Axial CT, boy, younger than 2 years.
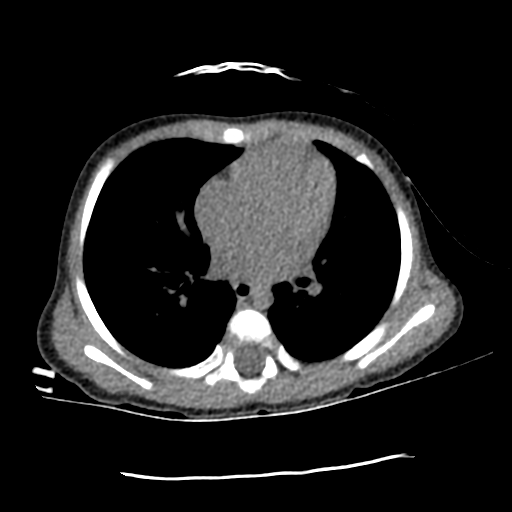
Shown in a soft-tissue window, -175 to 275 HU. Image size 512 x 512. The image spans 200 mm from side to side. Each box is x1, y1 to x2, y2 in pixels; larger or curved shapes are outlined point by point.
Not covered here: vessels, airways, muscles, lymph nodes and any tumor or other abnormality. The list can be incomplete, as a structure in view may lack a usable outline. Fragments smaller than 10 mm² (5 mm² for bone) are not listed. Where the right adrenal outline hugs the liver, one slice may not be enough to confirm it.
Anatomy:
[{"structure": "spinal canal", "location": ["x1=234 y1=344 x2=264 y2=373"]},
{"structure": "right lung", "location": ["outline [177, 138, 232, 146, 241, 151, 201, 184, 193, 200, 193, 219, 201, 243, 209, 252, 207, 268, 199, 274, 185, 269, 182, 273, 184, 279, 175, 287, 161, 287, 166, 294, 174, 295, 179, 307, 184, 308, 191, 301, 186, 292, 195, 285, 225, 282, 233, 292, 235, 304, 221, 338, 204, 359, 192, 365, 170, 367, 137, 355, 106, 326, 86, 284, 84, 245, 94, 207, 110, 175, 138, 150] with a hole [181, 199, 186, 209, 186, 224, 193, 236, 190, 240, 177, 228, 173, 214]"]},
{"structure": "left lung", "location": ["outline [318, 142, 332, 146, 363, 165, 379, 181, 397, 219, 399, 268, 391, 298, 377, 322, 344, 351, 311, 361, 295, 357, 288, 351, 274, 332, 268, 311, 276, 299, 273, 288, 277, 284, 288, 284, 293, 294, 300, 294, 301, 299, 308, 302, 319, 302, 316, 297, 324, 290, 324, 284, 318, 280, 314, 270, 314, 261, 332, 227, 338, 176, 334, 162, 318, 148]"]},
{"structure": "heart", "location": ["outline [279, 138, 296, 139, 311, 145, 333, 166, 336, 189, 329, 225, 311, 258, 296, 271, 263, 281, 236, 279, 219, 272, 212, 263, 210, 245, 202, 236, 195, 217, 196, 198, 208, 180, 250, 149, 266, 140]"]},
{"structure": "esophagus", "location": ["x1=235 y1=281 x2=257 y2=299"]},
{"structure": "bones", "location": ["outline [78, 280, 85, 287, 97, 314, 122, 352, 121, 353, 114, 349, 100, 336, 88, 319, 78, 296]", "outline [109, 161, 111, 162, 111, 167, 97, 194, 81, 242, 81, 220, 86, 199, 97, 174]", "outline [87, 345, 92, 345, 126, 371, 139, 378, 146, 380, 151, 384, 151, 387, 149, 389, 146, 389, 115, 368, 104, 363, 97, 362, 88, 357, 84, 352, 84, 347]", "x1=173 y1=346 x2=223 y2=377", "outline [228, 352, 231, 352, 233, 356, 234, 368, 239, 377, 243, 381, 260, 379, 263, 376, 262, 372, 265, 367, 266, 358, 268, 356, 273, 360, 277, 371, 274, 376, 267, 378, 259, 389, 252, 393, 244, 391, 234, 380, 222, 378, 217, 380, 212, 385, 207, 383, 205, 380, 206, 377, 220, 368, 224, 363, 225, 357]", "x1=223 y1=128 x2=244 y2=142", "x1=230 y1=309 x2=270 y2=341", "x1=278 y1=346 x2=298 y2=369", "outline [428, 304, 432, 304, 434, 307, 434, 312, 431, 316, 425, 321, 409, 329, 390, 347, 378, 355, 365, 367, 361, 368, 358, 365, 366, 355, 365, 354, 354, 359, 344, 358, 347, 352, 354, 346, 374, 330, 383, 326, 384, 332, 380, 339, 367, 352, 370, 353, 381, 347, 398, 333, 416, 312]", "x1=357 y1=154 x2=371 y2=166", "outline [399, 210, 401, 210, 404, 214, 411, 234, 412, 260, 405, 287, 399, 298, 395, 301, 395, 294, 398, 285, 402, 259, 401, 231, 398, 217]"]},
{"structure": "skin surface", "location": ["outline [264, 112, 311, 112, 337, 118, 365, 131, 389, 153, 411, 186, 431, 251, 459, 295, 461, 315, 451, 336, 408, 372, 332, 405, 297, 413, 227, 421, 198, 421, 158, 411, 104, 405, 85, 395, 69, 379, 52, 372, 40, 352, 38, 326, 54, 284, 70, 200, 92, 155, 116, 133, 144, 120, 174, 114, 244, 116]"]}]